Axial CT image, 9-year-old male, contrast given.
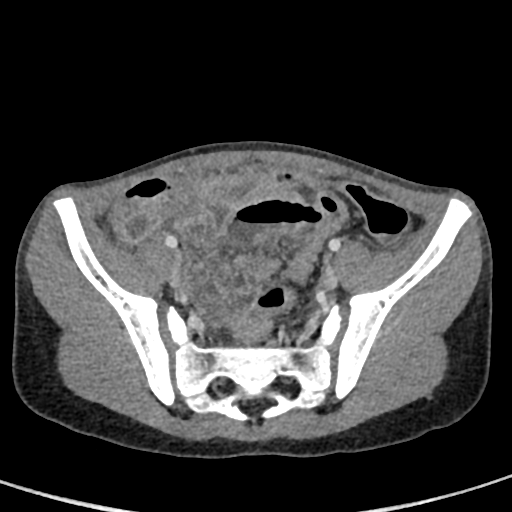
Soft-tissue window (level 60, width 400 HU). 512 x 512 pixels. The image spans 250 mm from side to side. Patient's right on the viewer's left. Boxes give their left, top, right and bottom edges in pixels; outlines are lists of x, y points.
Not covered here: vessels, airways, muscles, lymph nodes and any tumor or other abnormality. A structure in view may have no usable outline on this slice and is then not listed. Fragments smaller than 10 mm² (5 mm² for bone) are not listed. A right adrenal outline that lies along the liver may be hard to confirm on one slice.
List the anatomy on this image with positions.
Small intestine: outline (247, 162) (280, 166) (330, 183) (314, 194) (313, 207) (321, 215) (307, 235) (279, 235) (272, 250) (258, 244) (246, 247) (220, 245) (217, 248) (218, 258) (226, 264) (231, 264) (243, 253) (252, 253) (274, 257) (281, 269) (256, 296) (231, 313) (227, 327) (216, 328) (205, 322) (184, 290) (183, 250) (172, 221) (177, 198) (175, 178) (180, 173)
Large intestine: outline (150, 176) (164, 176) (173, 183) (172, 210) (163, 225) (149, 237) (136, 244) (125, 244) (112, 233) (107, 222) (108, 211) (124, 188); outline (323, 191) (333, 192) (344, 203) (348, 210) (345, 223) (320, 248) (307, 283) (303, 287) (292, 286) (297, 295) (294, 308) (273, 317) (271, 332) (265, 340) (256, 344) (242, 343) (233, 330) (233, 315) (251, 304) (265, 290) (286, 283) (281, 278) (284, 268) (324, 215) (315, 205) (317, 195); outline (337, 180) (347, 180) (363, 184) (371, 193) (403, 206) (409, 213) (410, 218) (410, 228) (403, 241) (395, 246) (380, 244) (366, 230) (362, 211) (349, 197) (334, 186)
Skeleton: outline (63, 198) (73, 201) (87, 242) (105, 272) (124, 290) (155, 302) (158, 331) (167, 353) (173, 390) (171, 403) (164, 403) (154, 393) (125, 324) (115, 308) (76, 263) (55, 206) (55, 202); outline (334, 307) (340, 321) (333, 340) (326, 346) (329, 384) (316, 404) (295, 406) (267, 417) (265, 412) (277, 404) (278, 396) (293, 401) (302, 392) (299, 380) (294, 375) (283, 373) (277, 374) (257, 393) (248, 393) (226, 375) (217, 375) (208, 382) (204, 394) (213, 402) (232, 398) (232, 404) (244, 415) (243, 419) (217, 411) (197, 411) (180, 391) (176, 382) (179, 345) (168, 327) (170, 309) (183, 321) (188, 341) (198, 348) (307, 349) (319, 343) (324, 322); outline (453, 199) (466, 205) (470, 215) (459, 228) (443, 258) (390, 308) (355, 384) (345, 395) (339, 397) (336, 393) (338, 357) (348, 327) (351, 299) (358, 294) (381, 290) (402, 276) (429, 245)
Outer skin contour: outline (236, 141) (282, 142) (316, 148) (409, 180) (458, 190) (473, 201) (483, 218) (491, 246) (492, 329) (487, 383) (481, 397) (467, 414) (450, 425) (415, 439) (368, 451) (318, 457) (197, 459) (138, 451) (88, 437) (40, 416) (24, 403) (14, 385) (11, 368) (14, 275) (22, 234) (40, 201) (63, 184) (123, 172) (199, 145)